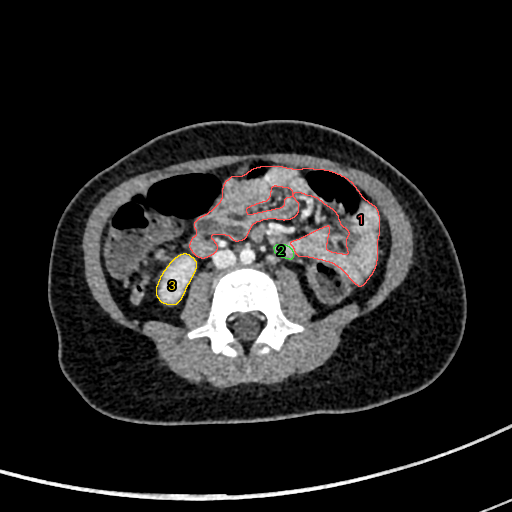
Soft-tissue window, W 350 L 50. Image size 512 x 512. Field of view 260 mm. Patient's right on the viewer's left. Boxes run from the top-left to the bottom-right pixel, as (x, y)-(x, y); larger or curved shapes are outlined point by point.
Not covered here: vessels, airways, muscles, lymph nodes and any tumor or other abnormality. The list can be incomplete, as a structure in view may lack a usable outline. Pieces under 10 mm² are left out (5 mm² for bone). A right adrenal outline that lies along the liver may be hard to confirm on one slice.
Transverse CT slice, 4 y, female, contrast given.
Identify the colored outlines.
1: small intestine
2: duodenum
3: right kidney
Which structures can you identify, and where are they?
The duodenum is at (273, 244)-(293, 259). Small intestine: outline (260, 166) (335, 172) (351, 181) (376, 207) (379, 215) (377, 260) (363, 285) (355, 284) (331, 262) (295, 253) (291, 241) (327, 225) (326, 248) (337, 253) (348, 252) (346, 238) (349, 233) (340, 224) (336, 213) (316, 197) (300, 192) (293, 194) (298, 202) (298, 212) (294, 217) (257, 221) (246, 237) (238, 241) (228, 235) (213, 234) (211, 237) (217, 245) (213, 254) (201, 258) (192, 252) (189, 244) (196, 234) (194, 222) (220, 201) (225, 181) with a hole (275, 185) (289, 188) (292, 195) (286, 197) (279, 208) (248, 214) (246, 209) (266, 201). Large intestine at outline (191, 171) (204, 171) (221, 180) (218, 200) (206, 212) (183, 220) (183, 232) (179, 237) (153, 247) (121, 280) (113, 278) (104, 260) (112, 214) (142, 188) (164, 177); (130, 283)-(144, 304); (307, 261)-(352, 304). Right kidney: (156, 253)-(196, 304). Skeleton: outline (241, 269) (252, 269) (266, 275) (275, 286) (283, 316) (302, 327) (301, 331) (288, 333) (278, 349) (264, 342) (257, 342) (268, 320) (258, 309) (232, 311) (227, 315) (225, 326) (233, 340) (226, 344) (235, 351) (234, 356) (221, 351) (216, 353) (207, 335) (192, 338) (188, 336) (190, 332) (208, 322) (220, 281); (263, 348)-(268, 352). The outer skin contour is at outline (274, 119) (312, 122) (354, 138) (399, 170) (431, 204) (451, 238) (465, 285) (465, 326) (452, 360) (424, 389) (386, 405) (355, 413) (195, 426) (138, 424) (100, 413) (71, 385) (58, 358) (48, 301) (48, 269) (54, 234) (64, 210) (92, 177) (161, 134) (206, 121).